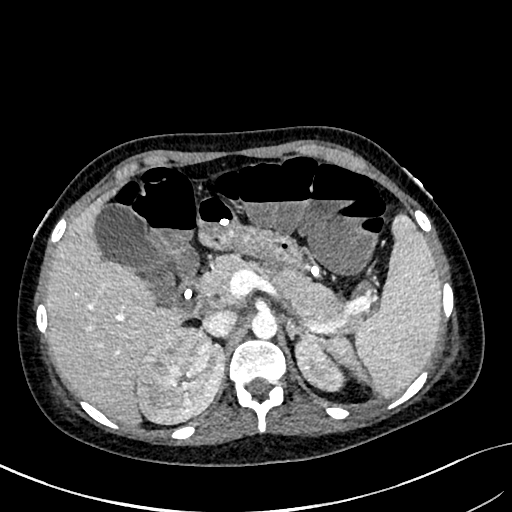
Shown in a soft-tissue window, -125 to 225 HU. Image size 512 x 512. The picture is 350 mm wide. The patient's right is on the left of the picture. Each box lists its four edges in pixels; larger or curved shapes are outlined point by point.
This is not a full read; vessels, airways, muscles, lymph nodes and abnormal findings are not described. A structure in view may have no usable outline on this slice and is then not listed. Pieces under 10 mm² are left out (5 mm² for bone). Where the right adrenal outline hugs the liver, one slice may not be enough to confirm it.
Axial CT image, female aged 15, with contrast.
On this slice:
Liver: outline (116, 189) (118, 191) (97, 209) (92, 221) (93, 244) (97, 252) (108, 262) (128, 269) (145, 286) (157, 305) (184, 311) (180, 323) (160, 336) (139, 363) (134, 391) (141, 422) (136, 426) (118, 423) (82, 399) (60, 374) (49, 343) (47, 288) (58, 244) (69, 224) (82, 210). Gallbladder at outline (106, 204) (123, 205) (144, 220) (149, 238) (162, 245) (165, 250) (165, 255) (159, 263) (151, 267) (132, 268) (114, 263) (101, 254) (94, 236) (94, 222) (98, 211). Large intestine at outline (153, 166) (181, 169) (192, 181) (196, 196) (197, 226) (190, 244) (198, 252) (200, 262) (197, 273) (177, 286) (169, 307) (158, 304) (147, 286) (131, 270) (159, 265) (166, 257) (165, 246) (150, 237) (147, 222) (140, 214) (125, 204) (112, 201) (126, 182); outline (297, 155) (310, 155) (319, 161) (338, 164) (369, 176) (387, 204) (383, 215) (385, 223) (371, 260) (355, 275) (342, 276) (326, 269) (295, 230) (285, 234) (256, 226) (240, 203) (230, 201) (214, 188) (216, 176) (235, 168) (259, 161) (281, 162). Right kidney at outline (180, 327) (195, 328) (213, 344) (218, 344) (223, 350) (224, 371) (213, 400) (204, 410) (179, 423) (156, 423) (143, 413) (138, 402) (138, 370) (149, 349) (164, 335). Duodenum: outline (196, 277) (199, 290) (205, 300) (193, 314) (185, 318) (186, 312) (182, 308) (173, 308) (171, 306) (171, 303) (178, 287) (182, 283). Small intestine at outline (210, 195) (218, 196) (225, 201) (245, 226) (271, 230) (305, 245) (321, 269) (321, 279) (314, 279) (280, 265) (265, 264) (242, 253) (203, 247) (197, 236) (198, 204) (202, 198). Pancreas: outline (233, 253) (260, 264) (292, 270) (328, 287) (345, 303) (345, 311) (339, 317) (321, 324) (300, 320) (287, 310) (277, 289) (262, 274) (248, 268) (237, 269) (228, 282) (229, 290) (235, 296) (244, 297) (245, 303) (212, 305) (200, 289) (199, 277) (213, 267) (217, 256); outline (359, 313) (364, 313) (366, 317) (353, 335) (346, 333) (336, 336) (329, 335) (333, 331) (344, 325) (352, 316). The spinal canal is at left=246, top=376, right=271, bottom=396. The left adrenal gland is at outline (290, 319) (305, 331) (315, 336) (306, 336) (300, 338) (296, 334) (292, 340) (286, 329) (286, 324). Left kidney: left=295, top=339, right=344, bottom=391. The spleen is at outline (400, 213) (415, 224) (431, 250) (441, 282) (442, 307) (438, 334) (428, 363) (408, 386) (391, 397) (383, 398) (372, 387) (351, 376) (321, 346) (320, 340) (343, 335) (353, 337) (362, 324) (379, 310) (394, 242) (392, 223). Skeleton: left=36, top=305, right=47, bottom=331; left=51, top=219, right=66, bottom=241; outline (82, 402) (85, 402) (95, 408) (116, 427) (111, 427) (94, 419) (83, 408) (81, 404); left=172, top=426, right=194, bottom=439; outline (257, 340) (269, 342) (276, 346) (281, 351) (285, 361) (285, 369) (275, 382) (265, 377) (255, 376) (242, 385) (251, 398) (259, 404) (270, 398) (269, 393) (275, 387) (279, 386) (283, 391) (281, 402) (272, 406) (266, 412) (263, 431) (258, 427) (258, 416) (255, 410) (243, 406) (239, 402) (236, 383) (230, 377) (230, 364) (236, 349) (248, 341); left=326, top=407, right=348, bottom=419; outline (424, 372) (426, 374) (426, 378) (421, 387) (413, 395) (401, 403) (393, 407) (389, 407) (391, 404) (398, 400); left=415, top=210, right=430, bottom=231; left=443, top=284, right=453, bottom=315. The outer skin contour is at outline (290, 126) (329, 126) (371, 140) (422, 184) (445, 215) (471, 268) (483, 318) (483, 359) (473, 385) (456, 402) (409, 425) (351, 449) (306, 461) (248, 467) (163, 465) (101, 451) (59, 429) (44, 414) (30, 391) (20, 358) (16, 323) (24, 264) (34, 233) (48, 210) (86, 165) (125, 142) (160, 134) (264, 131).